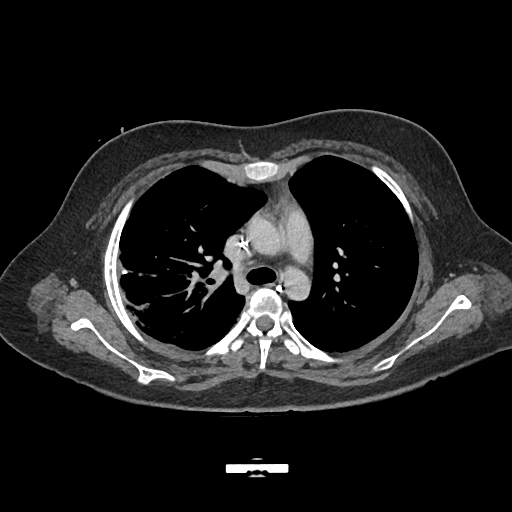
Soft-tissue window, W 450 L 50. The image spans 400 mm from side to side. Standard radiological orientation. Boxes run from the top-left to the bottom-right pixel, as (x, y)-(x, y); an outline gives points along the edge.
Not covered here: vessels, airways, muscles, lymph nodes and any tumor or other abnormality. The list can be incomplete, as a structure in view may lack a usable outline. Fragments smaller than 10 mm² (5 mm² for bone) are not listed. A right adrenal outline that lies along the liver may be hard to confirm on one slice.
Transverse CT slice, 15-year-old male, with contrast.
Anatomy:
[{"structure": "right lung", "location": ["outline (187, 166) (198, 166) (230, 184) (252, 188) (265, 196) (264, 203) (225, 238) (221, 253) (226, 265) (221, 257) (215, 259) (213, 254) (205, 253) (201, 244) (195, 252) (210, 265) (204, 274) (200, 269) (206, 266) (205, 263) (168, 256) (192, 269) (177, 274) (189, 281) (186, 287) (172, 293) (161, 293) (162, 298) (185, 292) (183, 301) (186, 302) (194, 289) (200, 287) (205, 291) (198, 302) (201, 310) (206, 300) (229, 278) (235, 292) (243, 297) (235, 320) (223, 336) (200, 349) (187, 349) (146, 332) (146, 328) (152, 328) (141, 316) (150, 315) (147, 310) (152, 303) (131, 301) (122, 286) (122, 277) (126, 274) (158, 276) (157, 273) (128, 267) (120, 257) (120, 238) (133, 208) (157, 182) with a hole (190, 224) (199, 231) (198, 234) (189, 228) with a hole (194, 303) (197, 305) (189, 312) (182, 313) with a hole (181, 330) (187, 335) (175, 340) (172, 336)"]},
{"structure": "vertebral canal", "location": ["(257, 315)-(273, 330)"]},
{"structure": "esophagus", "location": ["(273, 280)-(285, 295)"]},
{"structure": "left lung", "location": ["outline (321, 156) (341, 158) (376, 176) (399, 201) (411, 225) (417, 248) (415, 282) (403, 310) (378, 335) (344, 351) (328, 351) (312, 344) (296, 328) (289, 305) (308, 298) (315, 268) (312, 225) (290, 190) (289, 182) (299, 170) with a hole (338, 245) (346, 258) (337, 254) (335, 248) with a hole (333, 261) (340, 265) (336, 271) (331, 267) with a hole (336, 271) (342, 276) (337, 283) (331, 279)"]},
{"structure": "bone", "location": ["outline (81, 318) (89, 320) (98, 334) (122, 355) (145, 368) (163, 371) (169, 374) (173, 379) (168, 379) (166, 377) (155, 377) (146, 383) (139, 381) (138, 378) (140, 375) (140, 371) (131, 362) (110, 350) (91, 328) (81, 327) (77, 330) (73, 330) (71, 328) (71, 325)", "outline (130, 202) (131, 203) (127, 215) (119, 234) (118, 249) (116, 255) (116, 279) (123, 308) (135, 330) (141, 337) (140, 340) (127, 329) (115, 312) (108, 295) (104, 275) (105, 255) (112, 231) (120, 214)", "outline (265, 288) (273, 290) (279, 297) (281, 301) (279, 315) (281, 316) (284, 312) (288, 312) (291, 322) (298, 333) (333, 361) (325, 361) (312, 357) (307, 358) (300, 351) (296, 354) (293, 353) (284, 343) (286, 340) (294, 344) (296, 343) (284, 328) (285, 326) (290, 330) (292, 329) (287, 320) (280, 323) (281, 333) (279, 335) (269, 336) (267, 333) (273, 328) (274, 320) (266, 313) (255, 319) (255, 325) (262, 333) (260, 336) (257, 334) (253, 335) (247, 329) (254, 319) (252, 315) (240, 332) (227, 345) (225, 353) (207, 353) (239, 322) (242, 314) (249, 309) (249, 302) (254, 293)", "(231, 340)-(241, 350)", "(246, 162)-(277, 179)", "(260, 339)-(271, 368)", "outline (375, 167) (386, 173) (399, 187) (407, 201) (410, 214) (398, 196) (375, 173) (373, 169)", "outline (459, 295) (464, 295) (469, 300) (471, 305) (468, 308) (453, 309) (447, 314) (440, 324) (431, 333) (419, 339) (402, 353) (398, 354) (389, 367) (386, 367) (379, 371) (375, 371) (373, 369) (375, 365) (379, 364) (387, 358) (394, 356) (401, 348) (408, 346) (414, 340) (429, 331) (442, 318) (452, 302)"]},
{"structure": "body surface (skin)", "location": ["outline (337, 109) (383, 112) (425, 129) (449, 156) (476, 213) (511, 241) (510, 349) (387, 399) (335, 409) (257, 414) (185, 411) (122, 401) (41, 367) (1, 339) (1, 272) (48, 226) (81, 168) (104, 143) (125, 130) (153, 122) (192, 120) (229, 126) (260, 126)"]}]